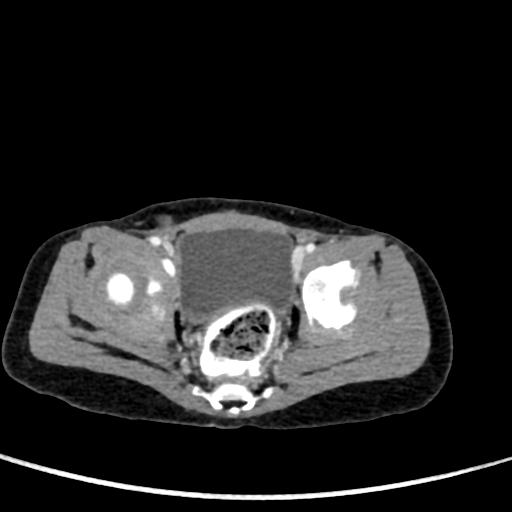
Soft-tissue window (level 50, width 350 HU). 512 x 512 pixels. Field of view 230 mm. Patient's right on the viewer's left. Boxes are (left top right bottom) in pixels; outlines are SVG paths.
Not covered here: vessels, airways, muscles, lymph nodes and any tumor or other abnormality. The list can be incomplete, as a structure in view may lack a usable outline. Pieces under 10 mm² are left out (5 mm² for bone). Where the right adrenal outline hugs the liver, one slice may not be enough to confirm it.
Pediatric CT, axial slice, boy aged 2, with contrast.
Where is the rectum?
Outline M249 302L266 304L275 316L271 347L262 360L264 373L252 380L219 382L209 379L202 373L199 365L200 349L208 322Z; about 9.8 cm² on this slice.
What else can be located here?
- Urinary bladder: outline M224 226L273 229L291 237L295 290L286 313L276 311L263 301L252 300L231 307L203 323L193 324L184 318L178 296L176 242L185 232Z; about 19.4 cm² on this slice
- Right proximal femur: (106 273 133 303); about 1.4 cm² on this slice
- Other bones: (149 282 159 292); (164 260 173 273); outline M226 384H234L240 386L252 396L264 392L266 390H269L270 393L262 401L257 400L249 408H246V402L242 398L229 400L223 398L220 400L219 407L216 408L206 397L195 395L197 387H199L207 394H211L221 386Z; outline M344 261L353 270L354 281L339 291V301L345 306H350L354 314L349 322L338 328L326 327L316 319H311L308 316L302 293L304 281L313 270Z
- Outer skin contour: outline M193 197L261 200L304 208L387 233L411 247L435 276L451 323L452 359L437 394L413 411L360 423L279 431L212 429L137 421L85 411L37 393L1 370V328L12 309L24 271L44 242L75 226L115 218L160 202Z